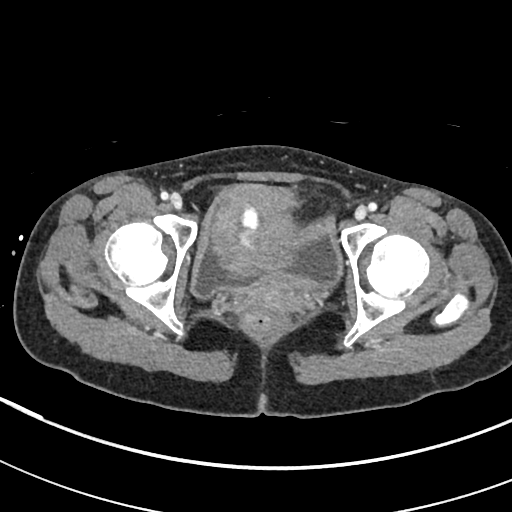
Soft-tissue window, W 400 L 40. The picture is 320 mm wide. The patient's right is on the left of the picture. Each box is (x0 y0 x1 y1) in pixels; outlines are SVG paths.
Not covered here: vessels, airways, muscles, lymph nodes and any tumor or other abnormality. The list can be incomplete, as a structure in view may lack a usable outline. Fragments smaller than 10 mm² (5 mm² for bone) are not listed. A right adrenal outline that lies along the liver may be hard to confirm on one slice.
CT, axial slice, female aged 16, contrast given.
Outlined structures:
Small intestine: outline M245 206L254 207L259 214L256 246L254 248L243 246L239 238L240 215L242 209Z
Urinary bladder: outline M216 197L223 201L216 234L217 246L221 258L227 264L236 266L277 264L305 232L334 216L336 238L343 259L338 282L327 290H316L282 277H270L242 290H219L206 299L194 296L190 292L194 255L204 217Z
Rectum: outline M248 306H262L282 313L288 318L289 321L286 331L272 343L260 344L255 342L242 330L238 323L241 312Z
Uterus and cervix: outline M271 280H281L297 286L303 294L305 300L304 307L298 312H283L272 307L258 304H249L235 309L233 307V301L236 294L250 290Z
Right femoral head: outline M133 222L148 224L161 234L160 250L167 259L166 265L158 277L140 285H131L122 281L109 266L104 255L109 237L121 226Z
Left femoral head: outline M392 235L406 236L415 240L424 249L429 259L427 276L409 296L404 298L388 297L378 292L370 283L366 271L374 245Z; outline M457 293L463 294L467 298L469 303L466 310L454 321L439 325L437 324L435 317L445 308Z
Other bones: outline M165 214H172L193 221L197 227L195 238L186 250L180 264L174 290L173 310L181 324V334L175 332L151 310L132 299L126 293V288L130 286H140L153 281L165 282L174 272L177 250L172 236L153 221L156 216Z; outline M364 223L381 226L385 228L386 232L369 241L359 253L356 261L359 286L366 294L373 292L388 298L399 299L404 303V307L401 311L378 322L347 346L342 337L347 330L353 327L356 321L357 300L352 267L342 245L341 234L346 228Z
Skin surface: outline M252 144L291 146L323 154L398 180L434 188L480 212L510 247V368L462 389L392 409L317 419L286 416L236 419L173 411L105 393L41 363L24 348L12 315L16 276L32 229L55 200L79 184L109 172Z